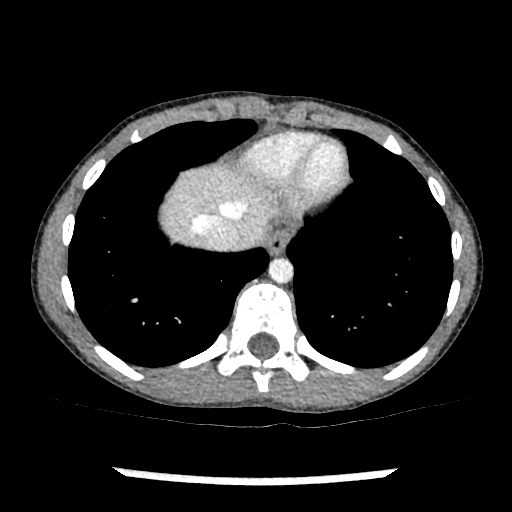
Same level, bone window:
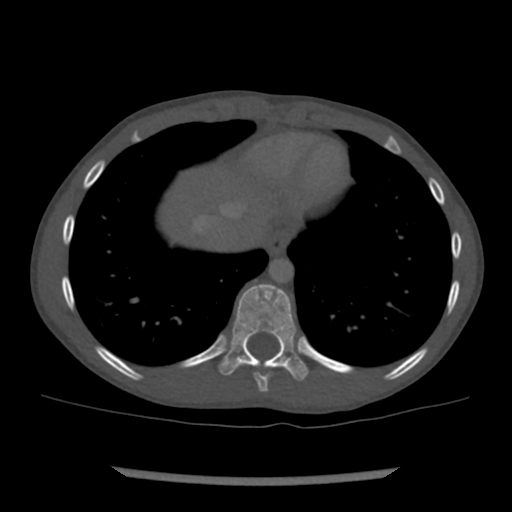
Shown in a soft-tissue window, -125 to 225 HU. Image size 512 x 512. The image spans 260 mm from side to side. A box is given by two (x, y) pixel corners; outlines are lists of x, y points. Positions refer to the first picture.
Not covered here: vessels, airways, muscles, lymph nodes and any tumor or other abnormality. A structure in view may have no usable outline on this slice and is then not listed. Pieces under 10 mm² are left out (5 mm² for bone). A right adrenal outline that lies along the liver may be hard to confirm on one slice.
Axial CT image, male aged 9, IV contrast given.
On this slice:
Vertebral canal at (248, 332)-(278, 359). Right lung: outline (228, 120) (250, 120) (254, 122) (255, 130) (214, 158) (179, 169) (155, 208) (155, 228) (170, 248) (179, 246) (218, 254) (237, 254) (260, 248) (268, 256) (267, 264) (237, 292) (227, 324) (202, 351) (168, 365) (139, 365) (123, 359) (92, 334) (76, 308) (68, 274) (68, 253) (78, 209) (106, 167) (129, 146) (177, 124); area 72.2 cm². The left lung is at outline (339, 130) (360, 134) (406, 160) (425, 181) (449, 227) (451, 282) (439, 322) (414, 351) (373, 367) (333, 359) (308, 340) (296, 312) (296, 270) (286, 252) (308, 223) (333, 210) (356, 182) (350, 172) (348, 145) (337, 133); area 67.6 cm². Heart at outline (281, 129) (328, 134) (341, 143) (346, 153) (348, 177) (340, 192) (324, 206) (304, 215) (288, 215) (269, 205) (246, 184) (231, 162) (233, 153) (252, 138); area 19.7 cm². Esophagus: (268, 226)-(292, 254); area 1.2 cm². Liver: outline (224, 163) (228, 163) (245, 185) (278, 213) (268, 221) (262, 241) (233, 250) (240, 236) (238, 231) (227, 220) (209, 213) (196, 214) (189, 223) (192, 234) (204, 237) (204, 245) (189, 245) (173, 239) (162, 228) (159, 211) (176, 180) (186, 171); area 15.6 cm². Bone at (61, 276)-(73, 310); (62, 214)-(73, 244); (83, 160)-(105, 188); outline (96, 346) (99, 346) (107, 350) (134, 371) (140, 374) (142, 377) (140, 379) (135, 380) (124, 375) (112, 367) (99, 356) (95, 350); (131, 130)-(140, 141); outline (221, 334) (225, 336) (227, 342) (225, 345) (226, 349) (223, 352) (195, 366) (186, 368) (180, 366) (182, 362) (208, 349); outline (263, 283) (280, 288) (289, 298) (295, 326) (293, 350) (308, 370) (302, 380) (295, 379) (283, 367) (264, 367) (262, 364) (243, 364) (228, 375) (219, 370) (218, 366) (230, 349) (239, 299) (247, 289) with a hole (260, 330) (273, 334) (279, 342) (279, 351) (262, 364) (247, 348) (249, 337); (253, 372)-(270, 391); outline (301, 336) (303, 336) (309, 345) (318, 353) (327, 358) (350, 366) (353, 370) (350, 373) (344, 374) (335, 372) (323, 366) (307, 355) (298, 352) (297, 342); (384, 135)-(401, 153); outline (422, 348) (427, 349) (425, 355) (411, 369) (394, 379) (386, 379) (384, 377) (386, 374) (397, 367) (403, 361); (428, 177)-(444, 204); (447, 280)-(459, 314); (452, 231)-(462, 258). The body surface (skin) is at outline (220, 91) (320, 98) (381, 116) (400, 127) (424, 150) (463, 200) (475, 223) (481, 245) (483, 268) (480, 290) (451, 345) (410, 384) (372, 403) (332, 413) (174, 407) (149, 401) (109, 382) (81, 362) (43, 320) (31, 287) (32, 252) (42, 218) (69, 174) (114, 127) (132, 114) (163, 102).